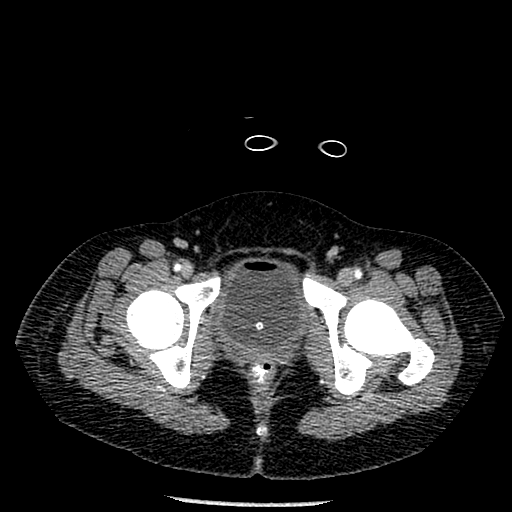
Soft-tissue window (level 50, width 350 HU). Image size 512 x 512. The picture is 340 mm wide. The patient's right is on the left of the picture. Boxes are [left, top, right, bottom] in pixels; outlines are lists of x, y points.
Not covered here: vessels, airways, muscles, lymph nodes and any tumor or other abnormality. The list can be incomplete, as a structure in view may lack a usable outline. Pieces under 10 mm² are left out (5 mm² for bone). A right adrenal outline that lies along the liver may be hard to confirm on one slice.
Axial CT image, 10-year-old girl, IV contrast given.
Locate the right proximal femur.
Outline 149,291 160,291 175,299 181,308 183,319 178,338 172,344 157,349 142,346 127,324 127,311 130,305 139,295.
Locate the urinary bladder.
Outline 250,258 286,262 298,273 305,326 299,341 287,349 253,351 226,340 218,333 217,315 228,272 236,263.
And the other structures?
Rectum: [249, 360, 276, 396]
Left proximal femur: outline 369,300 381,302 392,309 408,332 414,338 421,340 432,352 433,362 425,376 418,381 408,384 398,377 411,361 411,355 408,352 372,355 358,350 347,339 345,323 349,312 357,304
Other bones: outline 215,277 219,278 219,289 213,301 200,314 191,349 189,382 182,388 175,387 166,381 160,369 150,359 150,355 171,345 183,348 187,343 190,311 188,305 175,294 175,291 180,286 206,281; outline 306,278 327,286 345,298 345,304 339,309 337,315 338,344 341,347 345,344 354,351 359,351 371,362 366,369 363,384 353,393 342,393 335,386 335,366 329,341 329,329 323,312 318,307 310,305 306,300 303,288
Outer skin contour: outline 260,190 311,198 368,226 435,238 466,259 493,293 501,310 501,325 485,368 451,420 413,455 370,471 315,481 228,478 178,471 144,461 69,426 56,415 34,383 18,349 18,328 42,284 75,248 108,230 164,222 220,198